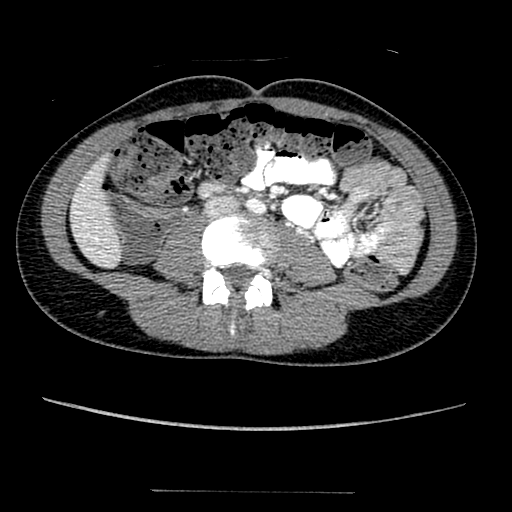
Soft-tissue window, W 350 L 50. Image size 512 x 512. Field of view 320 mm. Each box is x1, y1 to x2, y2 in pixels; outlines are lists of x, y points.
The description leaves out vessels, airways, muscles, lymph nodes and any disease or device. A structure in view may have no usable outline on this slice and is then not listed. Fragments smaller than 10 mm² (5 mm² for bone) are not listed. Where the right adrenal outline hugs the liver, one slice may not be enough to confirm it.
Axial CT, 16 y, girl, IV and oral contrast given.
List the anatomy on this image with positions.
Liver at outline [103, 154, 107, 155, 107, 159, 100, 186, 104, 195, 105, 208, 119, 243, 119, 260, 112, 268, 95, 264, 82, 252, 72, 233, 69, 215, 74, 191, 89, 168]; 13.7 cm². Large intestine: outline [255, 101, 360, 128, 377, 145, 379, 157, 340, 167, 327, 157, 308, 160, 295, 150, 279, 147, 273, 138, 265, 137, 255, 146, 255, 163, 238, 179, 211, 177, 194, 167, 188, 173, 193, 184, 192, 195, 180, 206, 179, 217, 169, 229, 156, 256, 143, 264, 127, 264, 102, 185, 108, 161, 121, 140, 134, 128, 152, 120, 218, 111]; x1=341 y1=256 x2=400 y2=292; 78.9 cm². Duodenum at x1=197 y1=180 x2=225 y2=199; 1.6 cm². The small intestine is at outline [269, 139, 280, 149, 296, 153, 309, 163, 327, 159, 340, 170, 381, 159, 402, 168, 407, 182, 419, 192, 425, 207, 424, 233, 410, 270, 404, 275, 372, 253, 354, 258, 337, 269, 313, 234, 283, 215, 282, 200, 297, 193, 307, 194, 329, 208, 340, 206, 348, 194, 336, 187, 277, 181, 264, 192, 259, 192, 243, 185, 240, 181, 256, 166, 258, 145]; 50.4 cm². The bones are at x1=201 y1=215 x2=264 y2=267; x1=203 y1=268 x2=229 y2=304; x1=244 y1=275 x2=271 y2=309. The skin surface is at outline [197, 74, 229, 76, 253, 86, 290, 78, 336, 84, 392, 114, 440, 156, 459, 182, 471, 208, 477, 253, 467, 293, 457, 311, 439, 331, 413, 349, 381, 361, 302, 367, 247, 359, 165, 357, 118, 349, 68, 331, 36, 304, 20, 275, 16, 257, 16, 226, 26, 192, 40, 169, 63, 144, 98, 118, 159, 84].